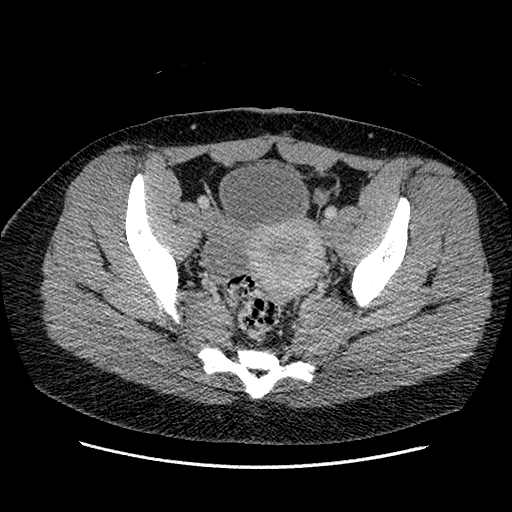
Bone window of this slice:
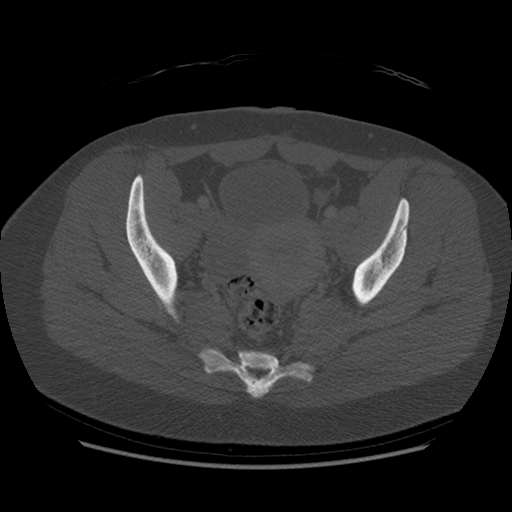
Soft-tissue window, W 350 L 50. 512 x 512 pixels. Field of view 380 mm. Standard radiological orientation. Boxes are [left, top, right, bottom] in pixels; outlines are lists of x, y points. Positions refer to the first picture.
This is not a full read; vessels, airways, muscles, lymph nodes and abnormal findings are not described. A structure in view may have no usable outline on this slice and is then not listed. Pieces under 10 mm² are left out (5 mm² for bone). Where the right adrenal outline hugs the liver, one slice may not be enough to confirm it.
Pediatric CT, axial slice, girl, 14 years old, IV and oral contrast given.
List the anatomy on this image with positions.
Large bowel: outline 241,272 248,272 263,292 276,300 280,307 280,317 276,326 262,337 254,338 246,335 222,300 220,283. The bladder is at outline 258,164 283,164 295,171 305,184 307,206 300,213 276,219 256,229 250,237 243,266 229,276 218,276 204,266 202,250 222,217 220,184 229,172. Uterus with cervix: outline 292,217 304,218 315,226 324,249 323,269 316,284 308,292 296,296 275,297 261,287 252,271 249,259 250,240 262,226. Bone: outline 138,174 144,179 145,213 148,216 148,225 157,242 164,248 167,246 166,249 175,262 177,284 172,303 175,318 162,304 158,304 157,301 160,303 161,300 155,295 143,276 144,274 127,241 125,230 127,200 132,182; outline 205,348 216,349 231,362 237,364 240,363 239,351 265,352 274,356 278,360 278,364 283,368 297,362 309,364 313,367 312,370 308,371 312,377 308,382 290,375 281,377 274,382 266,393 259,397 253,397 245,390 245,383 236,373 228,370 211,373 205,371 205,364 198,355 with a hole 247,366 268,369 269,372 258,379 247,371; outline 401,198 405,198 410,207 403,259 379,294 367,304 361,305 352,290 354,271 357,265 381,243. Body surface (skin): outline 236,107 284,107 320,112 408,134 472,169 500,196 510,219 510,293 491,354 475,386 459,408 402,431 346,443 208,443 140,433 111,425 55,401 36,385 18,349 1,293 2,227 54,171 95,140 161,116.